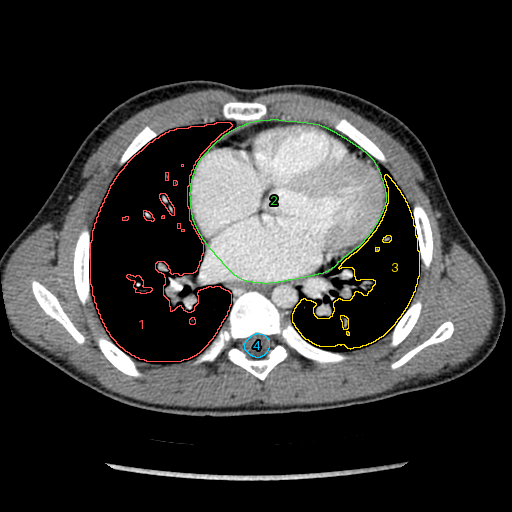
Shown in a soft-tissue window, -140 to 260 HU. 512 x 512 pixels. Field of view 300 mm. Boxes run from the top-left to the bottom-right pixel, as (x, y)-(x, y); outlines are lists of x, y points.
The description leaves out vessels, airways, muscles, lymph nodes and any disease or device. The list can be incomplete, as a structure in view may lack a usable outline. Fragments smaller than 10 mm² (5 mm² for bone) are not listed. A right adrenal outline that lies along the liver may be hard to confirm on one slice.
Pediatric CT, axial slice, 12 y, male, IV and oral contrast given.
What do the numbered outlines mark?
1: right lung
2: heart
3: left lung
4: vertebral canal
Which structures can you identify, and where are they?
| Organ or tissue | Where |
|---|---|
| Vertebral canal | (244, 333)-(269, 357) |
| Right lung | outline (216, 122) (230, 122) (232, 126) (200, 155) (187, 187) (189, 219) (203, 243) (197, 270) (182, 275) (171, 274) (163, 261) (158, 261) (155, 268) (164, 274) (163, 294) (169, 300) (171, 311) (179, 305) (188, 312) (192, 311) (198, 302) (198, 290) (208, 286) (228, 290) (231, 304) (213, 338) (196, 355) (181, 361) (139, 359) (110, 336) (94, 302) (90, 284) (90, 242) (94, 223) (118, 173) (149, 142) (169, 130) with a hole (161, 193) (173, 206) (173, 215) (161, 201) with a hole (128, 274) (138, 275) (143, 281) (142, 286) (152, 289) (145, 293) (136, 292) (135, 281) (129, 279) |
| Left lung | outline (385, 174) (400, 190) (413, 218) (419, 251) (415, 291) (395, 324) (375, 341) (350, 349) (343, 344) (316, 345) (305, 339) (292, 322) (294, 308) (305, 298) (316, 303) (313, 312) (318, 318) (328, 318) (334, 310) (335, 300) (349, 300) (355, 291) (366, 295) (372, 288) (374, 280) (356, 280) (351, 267) (338, 267) (368, 239) (382, 219) (388, 202) with a hole (341, 315) (348, 319) (346, 329) (342, 326) |
| Heart | outline (270, 119) (319, 124) (361, 148) (379, 169) (386, 202) (364, 241) (328, 271) (262, 283) (237, 277) (209, 248) (192, 219) (189, 192) (198, 161) (217, 140) (246, 123) |
| Esophagus | (243, 282)-(268, 290) |
| Bone | outline (33, 282) (37, 282) (43, 286) (56, 298) (63, 312) (73, 326) (83, 336) (84, 340) (81, 343) (79, 343) (59, 321) (46, 313) (41, 307) (32, 289); (73, 232)-(89, 302); outline (101, 339) (108, 341) (125, 354) (133, 363) (138, 374) (135, 376) (129, 375) (119, 370) (104, 355) (99, 345) (99, 341); outline (146, 127) (149, 128) (155, 135) (127, 159) (122, 161) (122, 156) (125, 151) (135, 138); outline (227, 333) (229, 335) (229, 338) (223, 341) (223, 345) (217, 354) (212, 359) (201, 360) (207, 353) (210, 352) (213, 347) (223, 339); (224, 102)-(265, 120); outline (277, 346) (281, 346) (285, 350) (286, 356) (277, 363) (263, 379) (260, 379) (243, 367) (233, 362) (228, 354) (232, 349) (236, 349) (243, 353) (245, 357) (250, 361) (267, 360) (269, 358) (269, 354) (271, 351); (230, 292)-(279, 338); outline (285, 329) (295, 332) (303, 341) (314, 348) (339, 355) (342, 357) (342, 359) (333, 362) (321, 362) (316, 359) (307, 357) (289, 344) (282, 334) (282, 331); outline (342, 120) (345, 120) (371, 141) (379, 149) (384, 158) (382, 160) (377, 158) (348, 135) (339, 130) (336, 126); outline (417, 303) (419, 303) (421, 306) (416, 322) (409, 333) (399, 343) (394, 345) (392, 342) (393, 333) (396, 326) (406, 312); outline (447, 321) (451, 322) (453, 325) (453, 331) (448, 338) (443, 341) (427, 345) (400, 366) (395, 368) (392, 367) (394, 363) (408, 352) (428, 340) (437, 329); (414, 207)-(433, 265) |
| Body surface (skin) | outline (191, 80) (241, 88) (287, 84) (324, 86) (363, 98) (405, 124) (428, 153) (455, 214) (501, 286) (503, 318) (488, 355) (455, 379) (378, 401) (315, 411) (215, 417) (162, 413) (116, 401) (72, 378) (23, 345) (12, 331) (1, 299) (1, 253) (33, 218) (84, 139) (103, 118) (140, 92) |